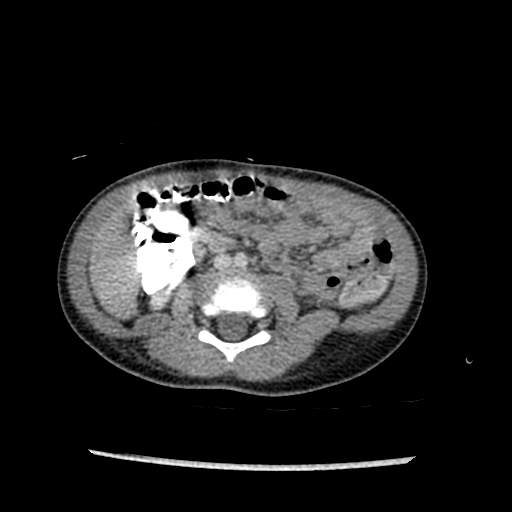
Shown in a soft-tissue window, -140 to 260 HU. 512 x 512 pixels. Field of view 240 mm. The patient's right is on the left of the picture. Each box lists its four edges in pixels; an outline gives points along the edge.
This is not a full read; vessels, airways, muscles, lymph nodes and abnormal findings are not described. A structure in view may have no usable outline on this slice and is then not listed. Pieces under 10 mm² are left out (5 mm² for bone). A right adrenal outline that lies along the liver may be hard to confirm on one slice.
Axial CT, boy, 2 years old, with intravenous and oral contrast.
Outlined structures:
- Liver: outline (129, 198) (134, 199) (128, 233) (137, 267) (138, 293) (134, 316) (131, 319) (118, 319) (104, 308) (94, 293) (89, 274) (89, 257) (99, 224) (114, 208)
- Right kidney: left=149, top=285, right=172, bottom=311
- Bones: outline (203, 330) (207, 331) (217, 339) (226, 343) (243, 342) (261, 331) (267, 333) (269, 335) (269, 339) (262, 344) (247, 347) (238, 352) (233, 359) (229, 361) (226, 355) (213, 344) (204, 342) (198, 338) (199, 333); left=204, top=286, right=264, bottom=317
- Skin surface: outline (187, 159) (223, 159) (316, 170) (356, 182) (391, 202) (414, 228) (423, 247) (427, 269) (421, 310) (398, 348) (375, 367) (343, 383) (300, 395) (266, 397) (217, 389) (171, 388) (152, 383) (113, 365) (88, 346) (68, 322) (57, 288) (58, 261) (69, 228) (84, 206) (113, 182) (151, 166)